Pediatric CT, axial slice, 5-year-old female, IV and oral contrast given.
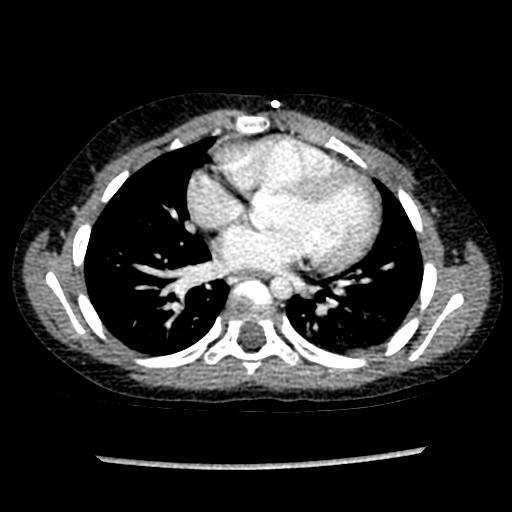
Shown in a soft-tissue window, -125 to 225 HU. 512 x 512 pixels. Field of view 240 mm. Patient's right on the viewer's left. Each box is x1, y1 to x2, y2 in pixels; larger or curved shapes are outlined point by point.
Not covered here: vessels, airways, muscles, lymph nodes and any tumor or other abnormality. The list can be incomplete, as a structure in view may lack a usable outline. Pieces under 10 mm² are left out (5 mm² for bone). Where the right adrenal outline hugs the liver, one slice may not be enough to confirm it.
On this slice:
[{"structure": "right breast", "location": ["outline [194, 93, 216, 94, 221, 102, 214, 109, 182, 121, 120, 153, 95, 171, 83, 172, 76, 167, 75, 160, 79, 152, 113, 120, 158, 100]"]},
{"structure": "right lung", "location": ["outline [207, 139, 211, 142, 191, 169, 185, 184, 186, 214, 181, 217, 173, 205, 159, 199, 157, 202, 192, 239, 198, 238, 203, 243, 209, 257, 172, 267, 170, 259, 155, 250, 150, 254, 159, 261, 159, 265, 132, 261, 128, 265, 130, 268, 153, 279, 152, 282, 136, 283, 131, 289, 154, 293, 149, 303, 156, 302, 152, 309, 161, 320, 146, 333, 138, 331, 138, 317, 143, 309, 137, 309, 131, 321, 131, 331, 125, 336, 117, 335, 92, 302, 86, 280, 86, 253, 94, 226, 114, 195, 137, 172, 166, 154]", "outline [216, 282, 222, 282, 227, 287, 223, 303, 209, 328, 202, 335, 192, 341, 187, 341, 174, 327, 186, 311, 186, 297, 194, 288, 201, 288, 211, 292, 214, 289, 214, 283] with a hole [193, 315, 198, 315, 200, 319, 192, 330, 185, 322]"]},
{"structure": "heart", "location": ["outline [272, 131, 285, 132, 373, 180, 381, 206, 380, 226, 367, 253, 350, 267, 326, 276, 279, 271, 229, 272, 217, 263, 192, 223, 185, 206, 186, 188, 190, 177, 212, 147, 233, 136]"]},
{"structure": "spinal canal", "location": ["x1=237 y1=323 x2=263 y2=349"]},
{"structure": "esophagus", "location": ["x1=237 y1=272 x2=268 y2=279"]},
{"structure": "left breast", "location": ["outline [287, 95, 334, 98, 382, 114, 421, 145, 437, 166, 439, 177, 432, 179, 418, 175, 375, 145, 332, 123, 290, 107, 284, 102]"]},
{"structure": "left lung", "location": ["outline [382, 188, 399, 203, 413, 231, 421, 261, 419, 289, 398, 327, 383, 342, 344, 352, 326, 349, 294, 328, 286, 314, 286, 305, 297, 295, 311, 300, 315, 313, 323, 316, 336, 307, 350, 289, 376, 283, 365, 272, 361, 262, 374, 249, 382, 232, 385, 219] with a hole [391, 259, 401, 267, 387, 272, 377, 269]"]},
{"structure": "skeleton", "location": ["outline [49, 272, 51, 272, 55, 276, 65, 300, 70, 307, 77, 322, 84, 330, 83, 333, 78, 333, 76, 331, 60, 299, 47, 283, 46, 275]", "x1=72 y1=226 x2=89 y2=264", "outline [81, 296, 85, 297, 88, 300, 95, 311, 100, 321, 101, 332, 103, 335, 102, 337, 98, 335, 86, 321, 79, 306, 79, 299]", "x1=102 y1=172 x2=127 y2=200", "outline [217, 318, 220, 319, 219, 322, 221, 329, 219, 333, 216, 337, 205, 345, 204, 350, 199, 356, 192, 361, 170, 367, 147, 366, 140, 362, 141, 360, 143, 361, 158, 358, 185, 350, 205, 336, 214, 325]", "x1=172 y1=140 x2=180 y2=147", "outline [233, 320, 241, 322, 238, 328, 236, 343, 245, 354, 257, 354, 267, 342, 264, 328, 260, 321, 269, 320, 272, 323, 272, 327, 276, 335, 296, 354, 297, 360, 292, 365, 276, 353, 255, 359, 237, 357, 229, 353, 222, 356, 215, 363, 208, 363, 204, 357, 205, 354, 224, 337, 228, 331, 230, 322]", "x1=234 y1=280 x2=269 y2=304", "x1=237 y1=116 x2=267 y2=132", "x1=243 y1=362 x2=259 y2=374", "outline [284, 317, 287, 319, 295, 332, 307, 342, 317, 348, 339, 356, 358, 359, 361, 360, 363, 363, 353, 368, 337, 368, 312, 361, 301, 354, 295, 345, 282, 331]", "outline [331, 137, 334, 137, 350, 149, 361, 159, 364, 164, 360, 165, 340, 151, 328, 147, 326, 143, 329, 141]", "outline [412, 320, 415, 320, 417, 323, 414, 332, 397, 351, 388, 355, 387, 352, 392, 338, 400, 329]", "x1=399 y1=191 x2=421 y2=229", "outline [457, 293, 461, 294, 463, 302, 445, 316, 435, 329, 423, 351, 415, 359, 411, 360, 409, 358, 410, 356, 423, 343, 437, 319, 445, 309, 451, 297]", "x1=421 y1=264 x2=436 y2=308"]},
{"structure": "outer skin contour", "location": ["outline [195, 92, 334, 96, 376, 110, 410, 132, 475, 210, 497, 252, 503, 286, 501, 305, 489, 335, 475, 355, 447, 377, 374, 399, 339, 403, 254, 401, 201, 404, 150, 401, 113, 393, 84, 378, 52, 354, 27, 325, 13, 291, 13, 256, 28, 215, 76, 154, 109, 122, 148, 102]"]}]